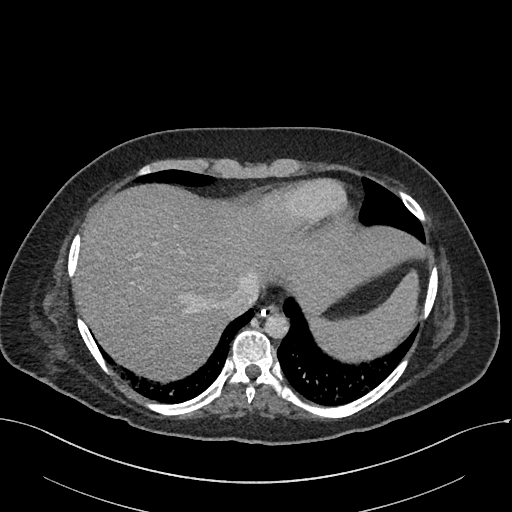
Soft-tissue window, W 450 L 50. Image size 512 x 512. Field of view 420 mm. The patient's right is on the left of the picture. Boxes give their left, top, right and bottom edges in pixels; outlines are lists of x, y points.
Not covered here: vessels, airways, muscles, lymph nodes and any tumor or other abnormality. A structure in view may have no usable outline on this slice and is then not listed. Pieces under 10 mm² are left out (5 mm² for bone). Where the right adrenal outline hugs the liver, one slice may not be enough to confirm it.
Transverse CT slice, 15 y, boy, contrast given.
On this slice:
[{"structure": "vertebral canal", "location": ["left=245, top=364, right=260, bottom=377"]},
{"structure": "right lung", "location": ["left=141, top=170, right=212, bottom=185", "outline (249, 310) (253, 313) (251, 318) (242, 325) (228, 341) (226, 341) (228, 346) (227, 354) (217, 376) (200, 393) (182, 401) (168, 401) (162, 395) (160, 396) (159, 393) (165, 386) (184, 380) (204, 367) (214, 353) (227, 326) with a hole (171, 389) (174, 390) (173, 397) (167, 394)"]},
{"structure": "left lung", "location": ["outline (288, 299) (298, 306) (315, 345) (325, 356) (342, 365) (362, 368) (364, 364) (370, 365) (389, 355) (408, 338) (411, 338) (411, 343) (397, 364) (375, 386) (363, 385) (363, 394) (359, 397) (333, 405) (318, 403) (290, 383) (278, 359) (278, 348) (292, 325) (284, 312) (284, 303)", "outline (365, 178) (382, 186) (394, 194) (403, 203) (419, 221) (423, 229) (423, 240) (392, 225) (384, 223) (366, 225) (360, 220) (360, 210) (366, 195) (362, 182)"]},
{"structure": "heart", "location": ["outline (318, 178) (338, 179) (346, 185) (346, 198) (351, 212) (335, 231) (310, 239) (294, 240) (274, 234) (261, 222) (257, 206) (267, 191) (293, 181)"]},
{"structure": "esophagus", "location": ["outline (272, 304) (278, 307) (278, 312) (274, 312) (266, 318) (261, 318) (256, 315) (256, 313) (261, 309) (261, 307) (266, 307)"]},
{"structure": "liver", "location": ["outline (145, 185) (174, 186) (205, 200) (250, 203) (261, 225) (275, 237) (289, 242) (311, 241) (346, 226) (381, 226) (411, 236) (425, 247) (427, 254) (424, 259) (408, 260) (370, 279) (314, 316) (307, 315) (290, 288) (262, 280) (258, 271) (250, 270) (239, 277) (238, 287) (222, 300) (228, 319) (205, 359) (185, 375) (156, 380) (125, 367) (107, 351) (83, 320) (73, 289) (84, 232) (92, 217) (113, 196)"]},
{"structure": "spleen", "location": ["outline (413, 268) (418, 272) (417, 309) (413, 325) (401, 341) (385, 353) (355, 361) (341, 359) (322, 349) (310, 327) (311, 318) (345, 320) (370, 312) (390, 297)"]},
{"structure": "bone", "location": ["left=68, top=236, right=80, bottom=275", "outline (78, 320) (81, 320) (87, 327) (107, 371) (105, 371) (102, 368) (86, 345) (78, 327)", "left=141, top=168, right=149, bottom=173", "outline (245, 331) (259, 332) (266, 337) (271, 355) (269, 372) (282, 389) (287, 388) (303, 404) (312, 407) (326, 409) (349, 404) (376, 388) (401, 363) (404, 361) (406, 364) (399, 377) (377, 399) (342, 417) (315, 414) (289, 400) (288, 396) (283, 397) (272, 384) (258, 383) (256, 380) (262, 371) (252, 362) (244, 369) (249, 380) (247, 382) (231, 381) (237, 371) (234, 364) (225, 372) (226, 378) (219, 394) (190, 412) (167, 415) (149, 406) (149, 404) (180, 404) (204, 392) (217, 379) (226, 361) (234, 361) (234, 342)", "left=246, top=387, right=254, bottom=402", "left=273, top=363, right=281, bottom=378", "outline (400, 193) (409, 196) (415, 201) (423, 213) (423, 219) (415, 215) (405, 205)", "outline (434, 268) (437, 275) (436, 293) (431, 308) (427, 315) (425, 316) (424, 309) (428, 286)"]},
{"structure": "body surface (skin)", "location": ["outline (267, 126) (336, 128) (370, 136) (408, 154) (443, 187) (481, 253) (499, 310) (497, 348) (485, 372) (474, 383) (426, 409) (374, 429) (323, 441) (265, 445) (198, 441) (143, 431) (56, 391) (1, 356) (1, 283) (42, 211) (79, 170) (115, 146) (155, 132) (179, 128)"]}]